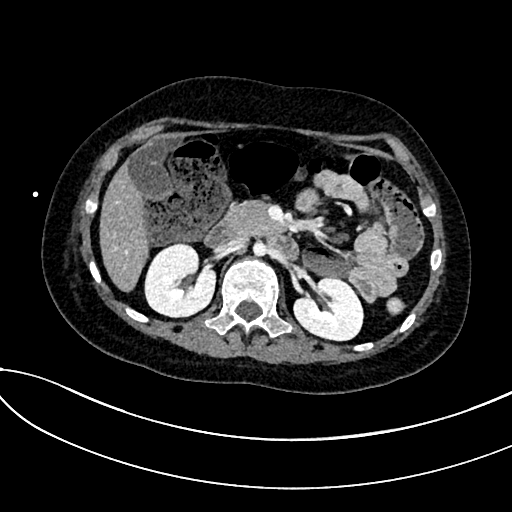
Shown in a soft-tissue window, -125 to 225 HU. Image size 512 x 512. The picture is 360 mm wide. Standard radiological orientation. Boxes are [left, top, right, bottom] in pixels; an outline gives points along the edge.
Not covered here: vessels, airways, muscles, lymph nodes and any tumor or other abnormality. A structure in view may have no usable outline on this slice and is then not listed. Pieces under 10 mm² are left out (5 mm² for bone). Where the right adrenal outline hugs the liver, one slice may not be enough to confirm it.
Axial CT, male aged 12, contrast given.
Structures:
| Label | Position |
|---|---|
| Liver | outline 124,161 129,180 142,200 141,221 148,243 147,255 137,282 134,288 127,292 118,288 106,270 99,235 100,214 106,191; 21.7 cm² |
| Gallbladder | outline 158,140 164,141 167,145 167,155 162,165 171,180 173,192 164,199 153,201 141,194 133,184 129,176 127,160 129,156 142,145; 10.1 cm² |
| Large intestine | outline 206,133 214,133 220,139 218,150 232,191 231,201 201,241 151,246 143,222 144,199 152,203 161,202 175,192 172,177 164,165 169,155 167,138; [295, 163, 308, 181]; outline 310,244 315,244 338,256 351,260 354,264 347,276 344,278 338,276 319,276 307,269 302,261 302,251; [342, 153, 355, 161]; 40.5 cm² |
| Right kidney | outline 174,244 185,244 192,247 198,257 194,269 174,279 175,289 184,292 192,291 200,272 205,268 211,268 215,273 215,287 210,302 201,310 184,317 172,317 159,313 149,305 145,294 145,277 152,260 160,251; 17.7 cm² |
| Duodenum | outline 222,220 225,220 231,226 235,232 235,236 214,247 206,245 203,242 205,236 217,223; outline 270,235 283,235 292,238 295,241 298,248 297,258 294,260 289,260 283,251 270,248 267,244 267,236; 5.4 cm² |
| Pancreas | outline 245,200 258,200 266,203 267,215 272,220 280,222 283,225 283,233 272,233 267,235 252,234 238,237 233,226 225,219 224,216 230,208; 7.5 cm² |
| Small intestine | outline 252,141 269,141 282,144 291,148 298,155 299,160 292,178 280,190 252,196 244,186 231,179 227,163 228,154; outline 359,154 375,155 380,160 381,174 402,189 417,208 425,234 421,249 408,262 408,272 397,280 396,290 387,297 378,297 373,303 367,303 348,281 356,261 347,251 353,248 356,238 376,216 359,212 351,199 335,197 326,198 309,213 300,213 294,207 298,192 313,184 310,158 331,156 335,160 332,169 347,174 348,166; 61.2 cm² |
| Spinal canal | outline 244,301 254,302 260,307 262,312 252,320 243,318 235,311 235,309 240,303 |
| Left kidney | outline 323,278 336,278 345,282 361,302 363,323 358,333 348,340 331,340 315,335 304,328 294,315 294,302 298,298 306,296 314,301 320,311 330,313 332,311 332,301 318,287 319,280; 14.6 cm² |
| Spleen | outline 391,296 397,296 407,304 405,310 397,316 390,315 385,308 385,303 387,299; 1.8 cm² |
| Bones | [86, 200, 96, 211]; [90, 262, 100, 281]; [126, 309, 147, 321]; outline 254,260 273,271 277,283 275,312 291,327 291,330 272,337 267,330 257,324 251,325 247,330 239,322 224,333 218,333 214,329 209,330 205,326 209,319 214,319 224,304 222,288 226,273 238,263 with a hole 248,296 256,301 263,310 259,317 249,323 234,312 236,305; [355, 344, 372, 349]; [400, 314, 414, 331]; [424, 205, 435, 215]; [431, 250, 441, 269] |
| Skin surface | outline 201,76 233,76 279,86 354,92 389,106 414,128 451,184 461,205 469,236 471,277 467,310 459,333 441,356 416,373 386,385 341,395 314,395 249,383 208,383 164,377 103,354 70,326 50,295 41,255 46,214 62,171 78,147 115,114 168,84 |